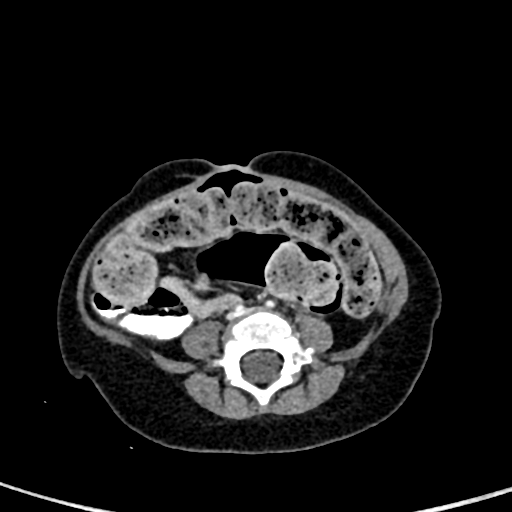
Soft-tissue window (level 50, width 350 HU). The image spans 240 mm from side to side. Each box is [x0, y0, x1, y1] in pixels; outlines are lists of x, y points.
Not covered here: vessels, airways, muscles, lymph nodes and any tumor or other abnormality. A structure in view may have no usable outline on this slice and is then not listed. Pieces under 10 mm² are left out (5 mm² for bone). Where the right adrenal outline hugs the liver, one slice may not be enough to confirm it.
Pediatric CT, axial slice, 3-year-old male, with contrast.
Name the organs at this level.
Small intestine and large intestine.
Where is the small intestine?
Outline 167,275 173,275 180,278 190,291 199,299 209,300 222,294 233,293 240,297 241,301 238,304 226,309 217,317 204,317 196,319 184,300 174,290 159,283 160,279 163,276.
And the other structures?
Large intestine: outline 227,168 253,172 280,186 336,206 351,217 371,247 380,276 379,298 369,315 352,317 341,305 333,313 315,315 262,288 239,284 212,282 207,292 199,292 194,289 194,257 206,243 153,254 158,268 155,285 173,291 193,317 192,324 180,335 165,341 151,340 109,324 94,312 90,296 97,289 92,271 102,245 156,202
Bones: outline 258,312 274,314 284,320 291,330 290,335 297,340 300,349 303,352 308,348 312,349 311,361 302,363 299,369 290,375 292,381 274,391 264,404 261,404 251,392 233,385 227,377 224,366 219,363 225,355 226,344 236,338 233,327 with a hole 263,347 270,347 284,357 280,378 266,390 260,390 246,382 240,376 238,362 248,350
Skin surface: outline 272,151 300,152 333,165 355,181 423,250 435,271 441,294 439,316 426,363 411,392 392,414 376,425 339,441 302,451 259,455 196,453 160,445 128,427 89,383 66,366 60,352 56,318 64,273 94,222 156,166 178,159 199,159 221,168 234,169